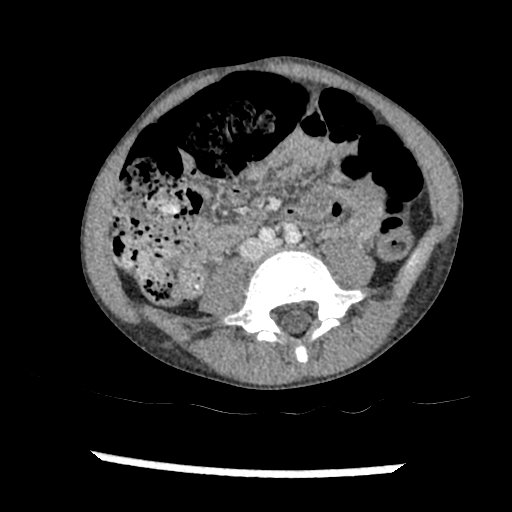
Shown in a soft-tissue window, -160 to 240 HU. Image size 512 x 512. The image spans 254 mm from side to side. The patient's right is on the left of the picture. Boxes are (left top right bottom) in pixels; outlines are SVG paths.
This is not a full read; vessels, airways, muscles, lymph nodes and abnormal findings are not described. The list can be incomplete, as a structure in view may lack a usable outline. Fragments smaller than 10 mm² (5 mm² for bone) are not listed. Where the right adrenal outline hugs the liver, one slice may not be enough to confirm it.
Axial CT image, 9-year-old male, IV contrast given.
Structures:
| Label | Position |
|---|---|
| Small intestine | outline M327 86L355 95L372 109L379 120L360 135L355 148L369 172L371 183L385 192L371 249L367 250L347 237L315 241L294 218L291 221H264L208 274L200 297L187 300L174 264L200 246L212 196V190L204 181L208 178L232 181L253 164L265 160L295 131L311 107L314 90Z with a hole M322 181L334 185L347 200L348 217L341 224L307 222L296 215L297 208L293 204H287L276 212L254 211L228 224L217 223L223 208L240 205L260 192L297 198L312 184Z; 39.7 cm² |
| Large intestine | outline M235 69L267 70L294 77L311 89L310 104L290 135L264 159L251 163L233 179L208 176L202 180L210 197L202 219L198 246L177 258L172 265L183 302L176 307H158L146 299L135 281L118 268L110 256L109 216L116 175L132 141L147 123Z; (299 184 347 224); outline M380 123L392 127L402 137L417 159L425 180L422 196L410 208V227L415 243L403 259L389 263L381 262L375 255L376 231L386 202V190L372 182L370 171L357 149L362 135Z; 75.7 cm² |
| Bones | outline M290 251L304 252L319 260L341 290L359 291L361 298L352 302L343 315L336 318L337 325L314 338L313 333L322 324L318 317L319 305L315 300L293 301L273 307L268 314L279 330L273 333L276 338L273 341L259 340L258 332H249L237 323H227L224 319L237 314L244 306L251 280L259 267L266 260Z; (296 346 307 362) |
| Skin surface | outline M266 56L299 57L326 64L395 102L420 121L445 149L457 171L462 193L461 224L453 260L437 297L422 318L395 344L359 369L329 381L287 389H252L223 383L169 365L143 350L107 317L96 302L84 276L80 250L82 218L94 180L107 158L149 106L173 84L202 72L203 68Z |